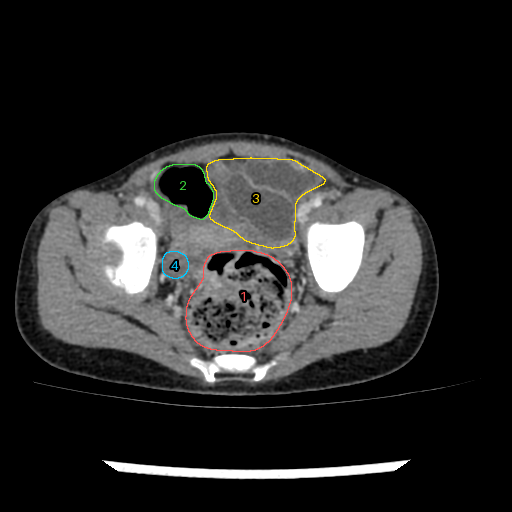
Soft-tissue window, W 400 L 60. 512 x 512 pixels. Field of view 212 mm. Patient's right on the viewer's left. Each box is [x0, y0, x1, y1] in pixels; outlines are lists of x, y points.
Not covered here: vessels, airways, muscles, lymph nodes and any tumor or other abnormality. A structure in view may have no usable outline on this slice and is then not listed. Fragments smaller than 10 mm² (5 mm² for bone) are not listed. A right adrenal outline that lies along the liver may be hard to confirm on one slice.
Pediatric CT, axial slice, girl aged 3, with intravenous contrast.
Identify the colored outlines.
1: rectum
2: large intestine
3: small intestine
4: gonad (ovary)
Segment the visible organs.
[{"structure": "small intestine", "location": ["outline 250,157 292,159 325,179 323,184 297,200 295,236 287,245 271,248 251,243 209,217 216,191 208,180 207,164 218,159"], "area": "12.9 cm²"},
{"structure": "large intestine", "location": ["outline 172,164 195,164 202,169 205,180 213,191 211,206 208,214 203,219 189,215 183,208 161,198 155,192 154,180 157,174 166,166"], "area": "4.0 cm²"},
{"structure": "rectum", "location": ["outline 230,250 253,250 273,257 284,267 291,281 291,300 281,324 271,339 255,350 204,347 194,340 186,325 186,306 203,277 207,257"], "area": "14.9 cm²"},
{"structure": "gonad (ovary)", "location": ["outline 169,251 178,251 186,256 188,261 188,269 183,276 178,278 172,278 163,273 162,258 164,254"], "area": "1.1 cm²"},
{"structure": "bones", "location": ["outline 134,222 139,222 150,228 154,233 155,259 147,285 141,291 129,293 124,287 114,284 106,273 107,268 113,270 122,262 124,253 114,241 106,240 106,233 113,226 124,226", "outline 224,354 246,355 253,358 254,362 251,366 244,370 227,369 221,366 213,374 213,381 208,381 203,372 191,363 191,360 195,358 206,366 208,366 216,362 215,358 217,356", "[254, 365, 269, 380]", "outline 351,221 358,223 364,234 359,267 351,281 343,289 333,292 325,291 316,281 310,265 308,230 315,223 344,224"]},
{"structure": "skin surface", "location": ["outline 221,132 270,134 304,145 391,188 417,210 435,247 438,293 427,333 405,364 383,377 338,389 275,397 208,397 81,377 49,364 28,345 18,327 14,298 22,247 38,214 66,192 154,150 187,138"]}]